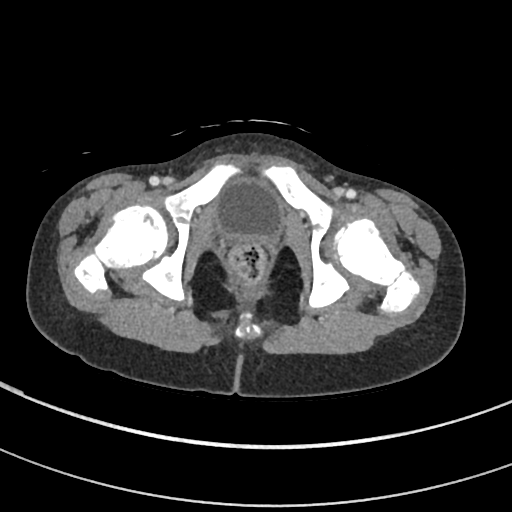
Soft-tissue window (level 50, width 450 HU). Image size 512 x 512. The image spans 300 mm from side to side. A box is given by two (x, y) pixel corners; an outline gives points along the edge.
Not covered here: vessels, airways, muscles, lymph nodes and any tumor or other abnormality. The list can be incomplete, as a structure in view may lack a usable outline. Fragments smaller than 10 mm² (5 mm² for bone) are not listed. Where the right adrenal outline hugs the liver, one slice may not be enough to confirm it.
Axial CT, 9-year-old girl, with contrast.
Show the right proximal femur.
Outline (133, 205) (150, 206) (162, 216) (167, 228) (165, 247) (157, 257) (145, 263) (107, 268) (104, 272) (107, 288) (98, 288) (92, 293) (80, 282) (74, 270) (83, 259) (94, 252) (94, 247) (113, 223) (114, 214).
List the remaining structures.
Urinary bladder: outline (243, 176) (255, 176) (265, 180) (279, 195) (284, 223) (281, 233) (276, 238) (229, 237) (219, 232) (215, 219) (218, 195) (227, 182)
Rectum: (227, 240)-(268, 303)
Left proximal femur: outline (359, 219) (373, 222) (388, 251) (408, 270) (419, 286) (417, 295) (401, 311) (383, 310) (382, 303) (386, 297) (386, 288) (346, 270) (338, 260) (335, 240) (339, 231) (348, 223)
Other bones: outline (217, 165) (230, 165) (238, 170) (226, 179) (213, 198) (204, 204) (197, 205) (192, 210) (189, 220) (182, 216) (176, 218) (178, 222) (186, 223) (189, 226) (188, 239) (181, 263) (181, 285) (184, 296) (181, 300) (175, 300) (159, 292) (142, 277) (145, 271) (158, 264) (165, 256) (169, 257) (178, 246) (178, 229) (166, 208) (165, 200) (199, 181); outline (272, 166) (293, 169) (301, 182) (331, 208) (329, 225) (319, 241) (319, 258) (325, 264) (331, 264) (349, 287) (330, 304) (321, 307) (312, 307) (309, 304) (313, 285) (312, 234) (320, 225) (313, 224) (304, 209) (295, 208) (287, 202) (276, 184) (264, 172)
Skin surface: outline (248, 131) (288, 138) (341, 168) (393, 184) (427, 203) (442, 217) (452, 231) (463, 259) (465, 308) (459, 335) (441, 360) (413, 377) (364, 391) (320, 397) (242, 397) (180, 391) (127, 379) (66, 353) (38, 330) (26, 301) (28, 264) (40, 223) (61, 195) (98, 172) (119, 166) (162, 162) (210, 138)